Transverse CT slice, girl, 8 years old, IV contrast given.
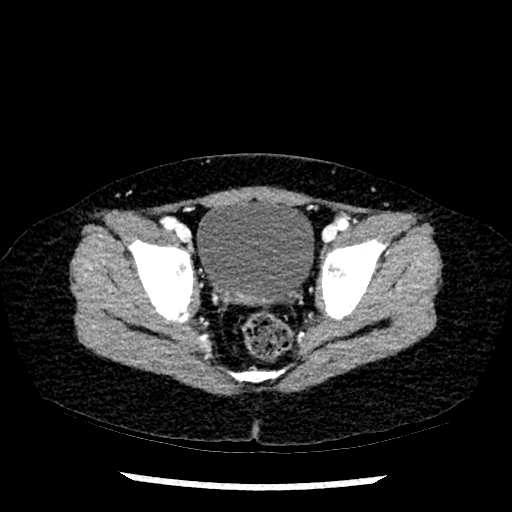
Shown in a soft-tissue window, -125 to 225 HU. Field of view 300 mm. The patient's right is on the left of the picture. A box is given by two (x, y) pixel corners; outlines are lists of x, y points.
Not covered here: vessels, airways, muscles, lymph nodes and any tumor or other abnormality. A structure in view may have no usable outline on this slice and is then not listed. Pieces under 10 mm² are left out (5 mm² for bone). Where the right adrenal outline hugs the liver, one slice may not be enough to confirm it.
Outlined structures:
| Organ or tissue | Where |
|---|---|
| Urinary bladder | outline (248, 201) (289, 206) (301, 212) (311, 224) (314, 237) (311, 267) (304, 280) (288, 293) (262, 296) (218, 285) (206, 275) (197, 247) (201, 218) (218, 206) |
| Rectum | outline (264, 310) (276, 315) (290, 328) (294, 335) (293, 347) (271, 361) (262, 361) (255, 357) (249, 351) (242, 333) (243, 322) (252, 314) |
| Uterus and cervix | outline (225, 288) (234, 291) (249, 292) (263, 298) (281, 298) (282, 303) (280, 305) (242, 305) (229, 298) (226, 294) |
| Skeleton | outline (136, 240) (160, 247) (175, 247) (188, 254) (193, 280) (190, 300) (186, 307) (188, 315) (184, 321) (169, 320) (156, 311) (140, 279) (134, 255) (129, 248); outline (281, 370) (283, 370) (283, 372) (277, 376) (269, 377) (260, 381) (250, 381) (244, 379) (240, 380) (233, 376) (231, 373) (241, 374) (244, 372) (253, 371) (278, 372); outline (373, 239) (385, 247) (376, 260) (366, 290) (348, 314) (339, 319) (330, 316) (326, 311) (321, 287) (322, 269) (327, 256) (338, 248) (361, 244) |
| Outer skin contour | outline (238, 152) (293, 154) (356, 168) (405, 186) (483, 222) (510, 240) (510, 297) (485, 367) (463, 400) (433, 419) (383, 433) (319, 445) (273, 447) (256, 443) (178, 441) (135, 433) (69, 411) (43, 395) (22, 358) (1, 297) (1, 255) (35, 223) (120, 178) (187, 158) |